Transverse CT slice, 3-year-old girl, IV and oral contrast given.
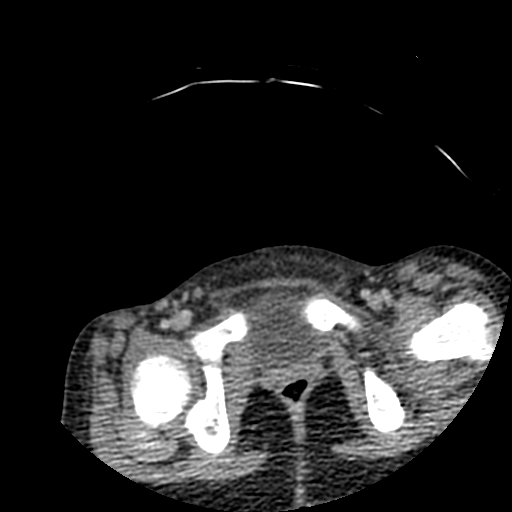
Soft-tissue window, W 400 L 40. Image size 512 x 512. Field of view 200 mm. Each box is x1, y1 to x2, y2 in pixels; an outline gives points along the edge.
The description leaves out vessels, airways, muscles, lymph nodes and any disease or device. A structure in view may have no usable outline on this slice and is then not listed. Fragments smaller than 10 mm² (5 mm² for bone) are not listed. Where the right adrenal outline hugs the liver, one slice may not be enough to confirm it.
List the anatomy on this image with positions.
Right proximal femur: outline [151, 356, 169, 356, 178, 360, 185, 367, 190, 381, 189, 395, 182, 410, 168, 422, 154, 427, 146, 426, 139, 420, 134, 411, 130, 393, 136, 368, 143, 360]; about 5.2 cm² on this slice
Urinary bladder: outline [273, 297, 288, 297, 300, 301, 303, 319, 323, 342, 323, 352, 317, 358, 303, 365, 274, 371, 261, 371, 253, 366, 249, 358, 252, 329, 249, 309, 262, 300]; about 6.6 cm² on this slice
Rectum: x1=273 y1=373 x2=313 y2=420; about 1.8 cm² on this slice
Left proximal femur: outline [464, 302, 479, 307, 487, 318, 493, 342, 493, 353, 489, 359, 476, 361, 468, 357, 460, 357, 446, 360, 424, 360, 410, 350, 410, 338, 417, 331, 454, 306]; about 5.6 cm² on this slice
Other bones: outline [209, 365, 212, 367, 215, 366, 221, 371, 220, 377, 224, 390, 225, 412, 229, 425, 228, 442, 216, 454, 207, 452, 201, 448, 194, 438, 194, 434, 187, 432, 189, 429, 184, 426, 189, 411, 199, 400, 203, 400, 206, 397, 207, 380, 203, 368]; outline [235, 314, 239, 314, 243, 319, 245, 332, 242, 337, 239, 340, 229, 341, 224, 345, 219, 356, 219, 361, 211, 361, 209, 359, 203, 360, 197, 353, 191, 341, 199, 333, 207, 332, 213, 329]; x1=306 y1=299 x2=355 y2=330; x1=365 y1=372 x2=404 y2=432
Outer skin contour: outline [286, 244, 322, 248, 365, 262, 386, 262, 432, 246, 455, 246, 483, 256, 510, 274, 506, 304, 510, 309, 503, 319, 492, 357, 461, 408, 418, 453, 376, 481, 325, 501, 311, 510, 200, 510, 191, 503, 147, 487, 121, 473, 93, 453, 70, 430, 62, 409, 66, 368, 72, 347, 88, 324, 107, 312, 153, 300, 214, 262]